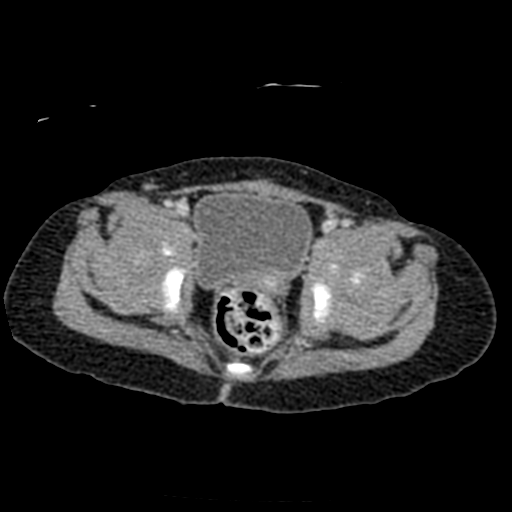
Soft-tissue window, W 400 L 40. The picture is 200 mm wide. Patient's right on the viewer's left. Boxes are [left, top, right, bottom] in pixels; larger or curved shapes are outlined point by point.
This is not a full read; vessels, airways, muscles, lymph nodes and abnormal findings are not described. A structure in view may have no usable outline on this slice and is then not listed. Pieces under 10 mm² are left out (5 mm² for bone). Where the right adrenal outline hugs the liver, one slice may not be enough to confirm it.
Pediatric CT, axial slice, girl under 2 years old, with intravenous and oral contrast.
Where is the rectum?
Outline 234,286 250,287 263,292 273,301 278,310 281,321 279,338 276,344 265,353 255,356 233,353 224,348 214,335 212,314 216,297 222,291.
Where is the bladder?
Outline 220,193 286,200 305,211 310,234 303,262 296,273 253,273 228,279 211,288 198,283 195,272 198,250 195,210 201,199.
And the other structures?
- Uterus with cervix: outline 257,275 274,276 283,279 287,284 286,290 280,295 274,295 255,285 235,282 235,280 239,278
- Head of the left femur: [350, 273, 359, 282]
- Remaining bones: [164, 269, 183, 309]; [228, 363, 249, 373]; [313, 284, 329, 318]
- Body surface (skin): outline 215,156 271,157 315,168 379,195 408,217 453,238 477,262 495,301 495,329 484,352 455,375 407,395 330,410 274,413 184,404 118,387 62,369 21,343 2,306 1,289 25,246 48,217 66,204 125,176